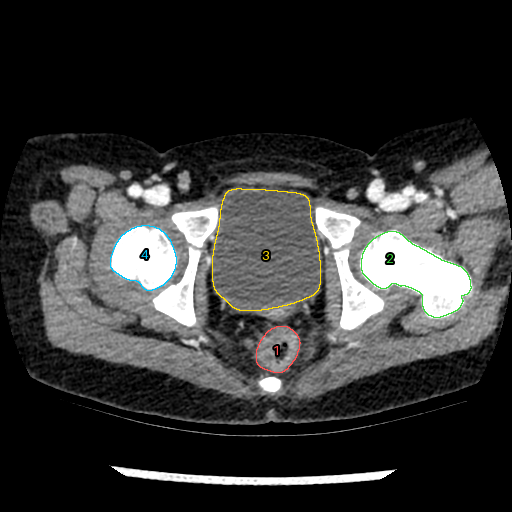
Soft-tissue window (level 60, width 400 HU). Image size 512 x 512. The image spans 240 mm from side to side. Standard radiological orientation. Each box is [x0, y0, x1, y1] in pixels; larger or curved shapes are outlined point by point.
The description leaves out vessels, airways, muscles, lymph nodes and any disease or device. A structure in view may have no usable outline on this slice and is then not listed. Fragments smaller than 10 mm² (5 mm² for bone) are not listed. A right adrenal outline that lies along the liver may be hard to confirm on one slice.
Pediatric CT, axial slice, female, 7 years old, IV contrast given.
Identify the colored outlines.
1: rectum
2: left proximal femur
3: urinary bladder
4: right femoral head
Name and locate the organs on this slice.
Urinary bladder: outline 236,188 296,192 308,198 320,260 320,284 313,295 278,307 239,310 216,292 212,281 212,255 220,209 225,193. Rectum at [256, 326, 300, 372]. The right femoral head is at outline 141,225 154,226 163,231 170,239 176,256 175,269 171,277 163,285 152,290 144,289 135,280 122,277 110,267 110,257 120,236 131,228. The left proximal femur is at outline 387,231 399,232 413,244 442,260 461,266 467,272 471,288 461,296 463,301 457,310 433,317 424,311 422,295 418,291 395,283 380,288 362,273 361,258 365,247 373,238. Other bones at outline 190,247 195,250 199,250 200,255 197,263 192,293 195,323 188,326 156,309 153,299 166,288 177,284 182,279 188,264; [172, 207, 217, 247]; [259, 377, 280, 392]; [316, 207, 359, 248]; outline 344,249 349,251 347,260 353,278 377,295 384,303 383,308 380,311 372,314 352,329 344,329 340,326 343,300 334,253. Outer skin contour at outline 452,120 470,123 481,137 510,208 511,229 510,302 483,370 463,389 356,419 309,424 223,426 175,421 116,409 54,389 38,380 28,369 1,302 0,239 1,209 20,158 35,138 58,132 106,132 169,148 219,136 271,132 315,136 368,150 410,130.